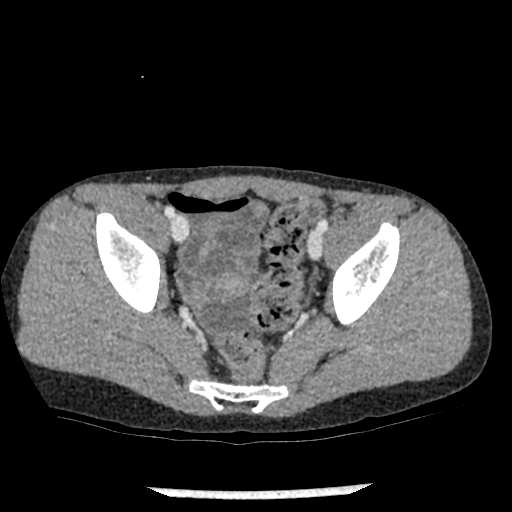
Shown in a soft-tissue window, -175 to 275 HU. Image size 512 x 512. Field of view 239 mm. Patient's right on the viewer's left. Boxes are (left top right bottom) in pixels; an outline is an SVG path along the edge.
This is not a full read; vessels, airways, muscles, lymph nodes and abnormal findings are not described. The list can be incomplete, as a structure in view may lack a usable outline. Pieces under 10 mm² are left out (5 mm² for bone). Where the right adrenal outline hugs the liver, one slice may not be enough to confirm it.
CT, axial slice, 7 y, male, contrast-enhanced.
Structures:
Small bowel: outline M171 190L207 200L248 196L269 207L263 235L266 272L249 293L250 310L244 326L217 333L206 332L180 293L175 279L179 265L176 251L187 239L190 225L187 218L168 201L167 195Z
Large bowel: outline M313 198L322 199L326 211L304 240L303 292L296 319L286 329L249 338L225 358L213 338L223 332L244 329L249 324L252 294L268 269L265 239L271 216L283 204Z
Rectum: outline M255 339L261 340L264 344V373L262 377L255 381H239L233 376L230 370L231 358L248 342Z
Bone: outline M103 212L111 214L121 227L142 240L157 256L160 265V282L156 301L148 312H141L132 307L117 292L104 271L95 233L97 215Z; outline M192 380L199 382H215L233 386L266 385L278 387L283 385L286 387L288 394L285 397L270 402L259 412L252 411V408H254L259 402L256 399L233 401L215 395L213 397L214 401L222 406V408L218 410L212 405L208 398L199 393L190 391L189 386Z; outline M384 222L398 230L399 250L396 266L371 305L357 319L344 324L338 319L334 309L333 278L337 269L367 243Z
Body surface (skin): outline M215 165L272 166L368 180L401 188L436 207L465 241L489 299L491 345L477 377L460 391L415 409L342 427L292 434H200L137 429L64 411L51 404L36 385L22 358L1 301V266L25 223L52 196L92 176L130 170Z